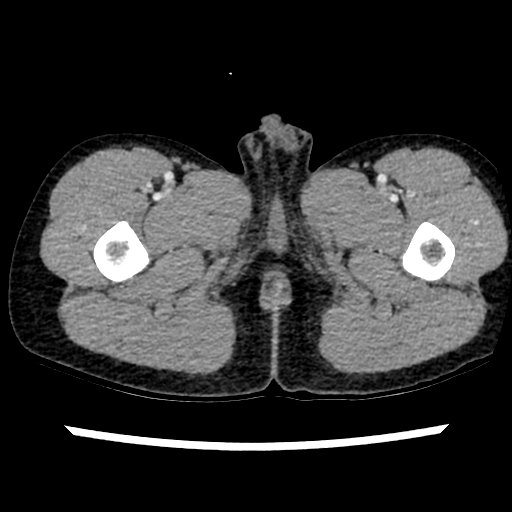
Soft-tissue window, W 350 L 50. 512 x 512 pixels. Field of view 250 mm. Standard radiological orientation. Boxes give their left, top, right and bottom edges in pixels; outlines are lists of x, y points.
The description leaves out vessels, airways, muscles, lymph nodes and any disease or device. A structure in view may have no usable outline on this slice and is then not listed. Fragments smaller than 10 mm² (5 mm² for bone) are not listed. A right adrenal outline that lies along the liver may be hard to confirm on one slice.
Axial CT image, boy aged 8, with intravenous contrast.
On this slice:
The gonad is at left=280, top=128, right=298, bottom=150. Bone at outline (120, 221) (127, 222) (133, 230) (147, 252) (148, 262) (130, 277) (120, 281) (114, 281) (106, 277) (98, 269) (93, 256) (93, 249) (97, 241); outline (424, 222) (429, 222) (444, 233) (450, 239) (455, 251) (454, 259) (449, 269) (441, 277) (434, 280) (427, 280) (414, 275) (403, 266) (402, 257) (416, 230). Body surface (skin): outline (272, 118) (303, 130) (320, 159) (372, 138) (427, 133) (464, 142) (490, 162) (510, 210) (511, 271) (510, 300) (495, 342) (486, 355) (437, 379) (377, 394) (317, 395) (271, 388) (240, 396) (206, 398) (151, 393) (111, 383) (39, 357) (20, 342) (12, 327) (8, 307) (12, 253) (39, 186) (66, 152) (85, 140) (105, 134) (150, 134) (175, 140) (228, 165) (236, 160) (242, 139) (258, 124).